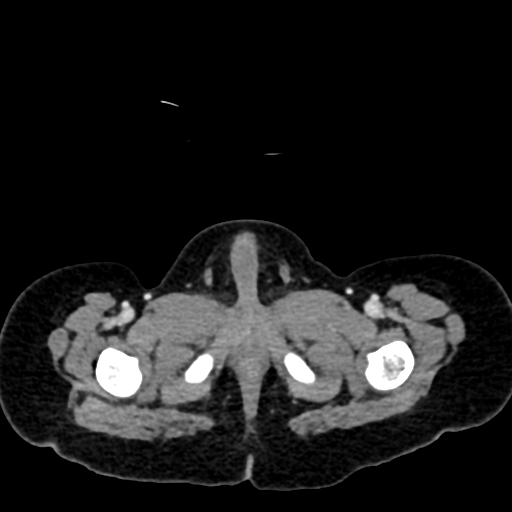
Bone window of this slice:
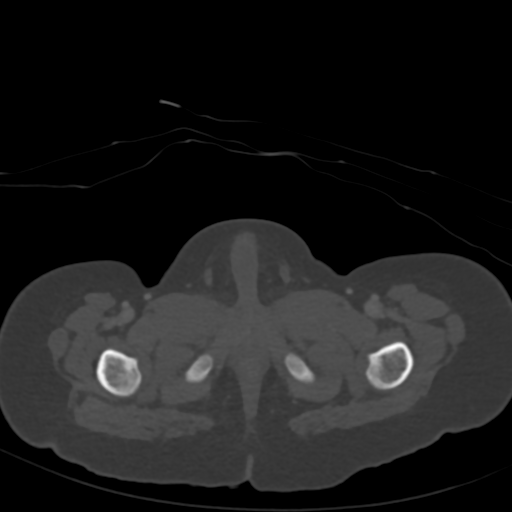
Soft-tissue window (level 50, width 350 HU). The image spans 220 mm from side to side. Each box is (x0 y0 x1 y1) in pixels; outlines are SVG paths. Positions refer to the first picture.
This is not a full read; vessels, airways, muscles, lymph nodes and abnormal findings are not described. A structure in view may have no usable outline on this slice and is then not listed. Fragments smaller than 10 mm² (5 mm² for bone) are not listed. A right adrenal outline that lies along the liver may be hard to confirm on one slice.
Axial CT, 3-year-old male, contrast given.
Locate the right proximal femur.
At (96 348 142 397).
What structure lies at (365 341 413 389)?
Left proximal femur.
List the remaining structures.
Other bones: (186 355 211 381); (285 354 313 382)
Skin surface: outline M244 219L264 220L290 230L321 261L337 270H351L395 256L426 253L458 256L487 270L510 290V405L477 426L445 435L331 486L291 492L265 491L249 486L144 483L107 477L28 442L1 418V316L27 286L53 270L94 261L121 264L142 278L153 280L168 268L199 232L221 222Z